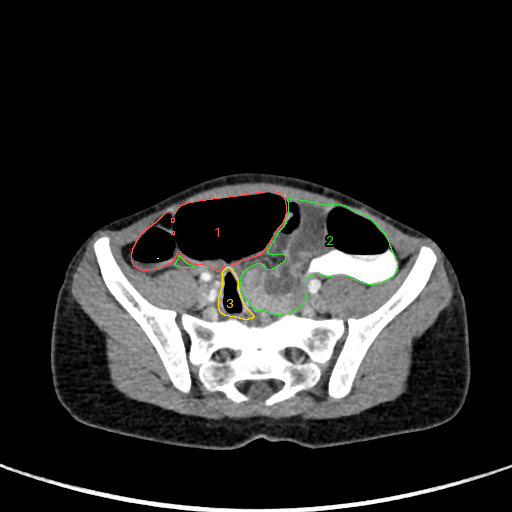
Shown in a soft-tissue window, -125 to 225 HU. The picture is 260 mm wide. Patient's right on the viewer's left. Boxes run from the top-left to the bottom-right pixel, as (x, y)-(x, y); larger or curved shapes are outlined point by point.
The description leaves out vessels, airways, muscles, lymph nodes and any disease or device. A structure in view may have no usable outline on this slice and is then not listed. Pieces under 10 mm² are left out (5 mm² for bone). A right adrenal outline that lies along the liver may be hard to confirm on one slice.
Pediatric CT, axial slice, 6-year-old girl, with contrast.
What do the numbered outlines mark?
1: large intestine
2: small intestine
3: rectum
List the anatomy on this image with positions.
Large intestine at outline (264, 191) (279, 192) (284, 197) (286, 214) (260, 254) (226, 265) (219, 271) (208, 265) (191, 263) (179, 251) (172, 262) (161, 267) (142, 270) (133, 265) (131, 252) (136, 240) (165, 212) (174, 213) (177, 207) (187, 202). The small intestine is at (174, 255)-(195, 267); outline (288, 198) (326, 205) (341, 204) (370, 217) (389, 241) (397, 261) (394, 275) (381, 283) (367, 284) (346, 275) (327, 277) (314, 273) (305, 281) (306, 299) (295, 311) (273, 314) (254, 309) (242, 293) (240, 276) (256, 263) (271, 269) (285, 259) (283, 254) (273, 255) (267, 251) (286, 222). Rectum: outline (226, 267) (231, 268) (235, 273) (238, 279) (238, 287) (241, 298) (245, 306) (253, 314) (254, 316) (252, 318) (243, 319) (234, 316) (224, 315) (219, 311) (218, 297) (222, 286) (221, 274). The skeleton is at outline (101, 238) (107, 240) (117, 266) (133, 288) (153, 306) (175, 314) (174, 321) (187, 355) (192, 340) (182, 322) (185, 315) (206, 322) (234, 320) (248, 328) (264, 328) (285, 316) (339, 320) (344, 330) (335, 341) (330, 356) (316, 364) (319, 370) (317, 379) (280, 401) (268, 403) (284, 387) (281, 379) (238, 380) (234, 387) (243, 399) (236, 401) (220, 389) (211, 391) (200, 377) (200, 366) (189, 360) (189, 387) (184, 391) (174, 384) (146, 333) (106, 285) (94, 248) with a hole (289, 345) (304, 349) (313, 362) (300, 368) (289, 364) (279, 354) with a hole (220, 347) (238, 349) (241, 354) (232, 362) (211, 361) (211, 353); outline (425, 247) (432, 251) (435, 262) (424, 286) (371, 342) (355, 372) (349, 390) (340, 397) (333, 396) (330, 393) (330, 379) (347, 338) (348, 321) (363, 318) (387, 302) (400, 288) (421, 250). Outer skin contour at outline (237, 173) (274, 174) (321, 184) (418, 230) (438, 245) (459, 281) (469, 335) (469, 388) (461, 408) (451, 419) (424, 431) (333, 448) (310, 449) (280, 442) (256, 441) (232, 450) (215, 451) (115, 435) (89, 427) (67, 412) (52, 383) (50, 337) (58, 292) (77, 250) (90, 235) (114, 220) (207, 180).